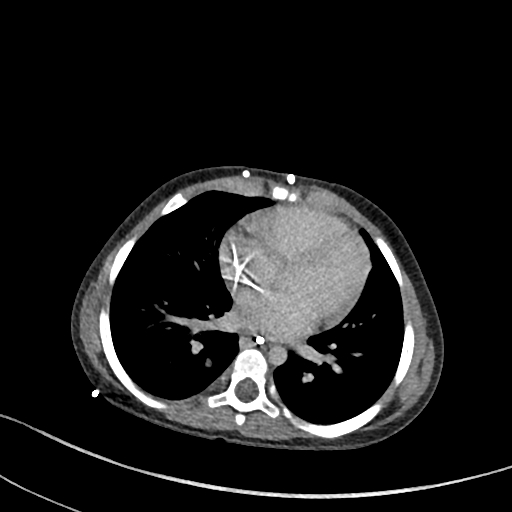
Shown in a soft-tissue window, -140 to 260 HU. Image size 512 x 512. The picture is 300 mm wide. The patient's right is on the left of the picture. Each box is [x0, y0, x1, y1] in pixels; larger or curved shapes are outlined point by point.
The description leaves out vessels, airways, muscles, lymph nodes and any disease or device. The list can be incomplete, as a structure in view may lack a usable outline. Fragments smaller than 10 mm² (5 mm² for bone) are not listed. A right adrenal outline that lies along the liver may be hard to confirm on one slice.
CT, axial slice, 3-year-old male, with contrast.
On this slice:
[{"structure": "spinal canal", "location": ["[234, 379, 259, 402]"]},
{"structure": "right lung", "location": ["outline 205,192 265,198 269,203 245,211 223,231 217,246 213,240 219,275 231,299 226,311 217,316 212,311 206,319 201,319 194,315 187,317 169,313 155,301 151,302 163,316 144,328 147,330 165,322 185,328 187,332 178,344 187,343 193,356 204,349 203,343 196,338 204,332 237,336 237,352 212,381 196,393 171,399 145,389 120,362 110,326 112,293 126,259 150,227 with a hole 207,355 214,362 210,370 203,366"]},
{"structure": "left lung", "location": ["outline 369,243 381,253 399,289 403,338 397,366 383,392 368,407 334,423 315,423 295,413 284,402 274,380 274,372 291,355 317,368 327,365 339,376 346,372 334,353 338,347 334,341 325,345 326,351 319,351 309,340 336,327 353,330 364,323 354,319 348,321 347,316 358,303 374,267 with a hole 350,350 362,351 365,355 354,358 347,353 with a hole 303,371 314,372 316,378 311,384 300,382"]},
{"structure": "heart", "location": ["outline 286,203 315,206 349,221 367,247 370,265 359,296 339,322 318,333 279,344 264,330 246,327 236,319 234,300 220,271 219,249 226,232 241,218 260,209"]},
{"structure": "esophagus", "location": ["[246, 332, 269, 353]"]},
{"structure": "skeleton", "location": ["outline 103,313 107,316 109,322 111,342 119,364 133,386 146,397 158,402 161,405 160,407 154,407 142,401 124,385 112,369 105,354 100,335 100,316", "outline 129,241 132,242 131,248 116,275 112,279 110,277 110,271 114,259 120,249", "[163, 194, 184, 213]", "outline 245,350 256,350 261,354 265,361 263,389 267,399 278,412 275,416 271,416 260,409 240,411 229,404 212,407 208,403 208,400 211,397 227,390 232,380 236,360 with a hole 247,376 257,384 259,393 253,401 244,403 235,396 234,387 241,379", "[236, 414, 243, 423]", "[273, 188, 287, 198]", "[285, 410, 289, 416]", "[290, 194, 295, 199]", "outline 376,405 378,406 378,410 368,421 356,429 341,435 334,437 325,437 311,433 303,428 303,426 306,425 329,426 337,424 353,418", "outline 378,240 383,241 393,255 401,275 400,281 397,279 378,245", "outline 408,326 411,328 413,332 413,351 407,371 403,378 398,382 396,380 396,373 402,353 404,335 406,328"]},
{"structure": "outer skin contour", "location": ["outline 217,166 285,172 289,174 289,183 297,174 340,184 376,205 399,229 431,294 443,338 443,361 437,385 423,409 402,429 382,441 352,449 279,449 242,445 197,437 146,421 110,404 93,385 78,359 71,334 72,308 88,268 120,224 156,189 187,172"]}]